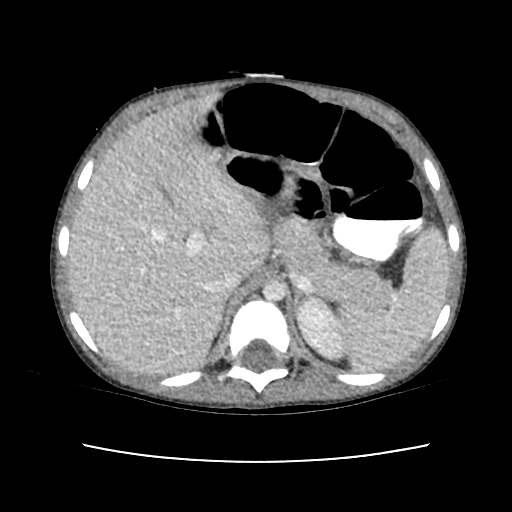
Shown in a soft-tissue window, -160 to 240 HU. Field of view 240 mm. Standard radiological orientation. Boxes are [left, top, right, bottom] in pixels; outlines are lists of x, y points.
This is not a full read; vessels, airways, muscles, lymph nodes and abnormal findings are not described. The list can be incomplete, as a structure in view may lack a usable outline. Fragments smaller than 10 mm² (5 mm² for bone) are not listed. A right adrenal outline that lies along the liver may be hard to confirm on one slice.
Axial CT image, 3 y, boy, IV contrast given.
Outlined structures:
| Label | Position |
|---|---|
| Spinal canal | [242, 338, 275, 372] |
| Liver | outline 214,92 221,93 203,114 197,127 197,138 216,155 215,165 225,180 259,208 269,233 270,250 264,262 223,299 201,367 162,376 131,373 103,353 74,307 68,274 74,217 101,157 125,129 168,106 |
| Spleen | outline 430,225 436,226 443,234 448,253 445,298 430,332 399,363 375,371 354,370 349,364 337,306 349,305 366,312 390,308 400,291 403,267 412,243 |
| Stomach | outline 233,152 270,157 283,162 291,173 291,185 287,192 273,201 264,202 235,185 224,175 219,165 222,157 |
| Pancreas | outline 288,217 306,225 332,260 346,266 372,269 389,282 394,291 392,303 382,309 363,309 318,296 313,284 306,277 288,271 274,240 274,226 |
| Small intestine | outline 300,165 315,171 326,186 343,188 351,194 349,206 329,223 329,233 333,242 331,249 322,244 305,222 293,215 282,217 278,213 277,207 292,188 295,168 |
| Large intestine | outline 256,81 281,82 327,98 351,102 387,125 415,160 425,201 425,226 403,241 381,263 353,261 338,252 330,229 332,222 354,200 349,189 326,184 313,167 302,163 243,150 217,151 205,146 198,130 207,111 227,89 |
| Right adrenal gland | [214, 300, 225, 337] |
| Left adrenal gland | [293, 288, 304, 318] |
| Left kidney | [298, 297, 344, 360] |
| Skeleton | [58, 227, 69, 255]; outline 73,312 77,314 91,337 96,347 96,351 93,350 82,339 73,326 70,318 70,315; [78, 161, 92, 189]; [162, 372, 199, 386]; outline 234,366 245,368 257,374 260,374 270,369 284,369 287,371 287,373 283,377 272,379 260,391 258,391 248,381 241,378 234,378 228,375 228,373; [229, 300, 289, 355]; [339, 373, 383, 385]; [424, 160, 439, 189]; [432, 305, 449, 337]; [448, 225, 459, 250] |
| Outer skin contour | outline 243,79 328,86 373,96 402,113 439,160 463,223 465,285 459,312 445,343 431,362 407,382 382,393 328,405 273,409 196,407 139,395 108,383 81,359 70,343 52,294 50,248 62,194 88,144 121,106 141,94 178,84 |